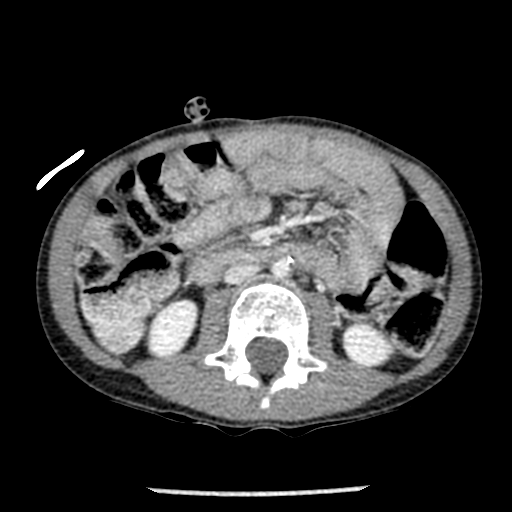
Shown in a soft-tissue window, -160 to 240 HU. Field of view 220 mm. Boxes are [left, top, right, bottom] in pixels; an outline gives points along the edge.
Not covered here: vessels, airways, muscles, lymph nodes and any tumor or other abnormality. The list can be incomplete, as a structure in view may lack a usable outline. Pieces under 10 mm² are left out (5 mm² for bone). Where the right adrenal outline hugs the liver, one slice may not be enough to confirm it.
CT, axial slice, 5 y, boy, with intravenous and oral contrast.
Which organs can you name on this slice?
Large intestine, right kidney, small intestine, duodenum, spinal canal and left kidney.
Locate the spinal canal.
At [248, 340, 285, 372].
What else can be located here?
- Large intestine: outline 207,139 224,144 235,169 212,166 201,173 195,183 203,199 200,211 166,232 166,239 180,248 177,285 153,308 135,344 125,353 112,353 95,336 83,312 74,269 83,226 106,187 126,167 166,148; outline 411,199 421,199 427,204 449,248 443,322 437,338 422,357 412,357 403,352 392,336 377,325 343,320 333,302 334,296 340,293 359,293 378,274 386,257 390,233 404,203
- Right kidney: [149, 301, 197, 356]
- Small intestine: outline 254,129 298,132 347,144 385,159 396,171 404,198 385,235 380,266 357,290 333,293 322,280 296,267 307,257 305,246 310,243 339,256 325,231 344,222 349,215 345,206 308,190 295,189 274,195 270,199 271,214 267,219 198,248 185,249 171,238 206,208 207,200 200,189 204,175 215,169 232,174 237,171 237,164 224,138
- Duodenum: outline 287,244 301,244 304,249 303,257 300,260 293,256 278,256 265,260 246,259 236,261 229,264 210,283 196,284 192,281 192,264 194,260 203,253 209,252 213,254 240,249 263,250
- Left kidney: [342, 324, 391, 365]
- Skeleton: outline 265,283 285,288 299,299 307,318 309,352 327,362 325,370 309,372 305,382 299,383 296,388 284,387 271,392 274,382 285,375 283,368 288,358 287,346 275,337 256,335 245,346 244,353 250,365 248,373 258,382 255,387 238,384 235,378 229,380 223,368 205,362 207,355 225,345 231,311 241,293; [262, 399, 268, 407]
- Outer skin contour: outline 286,115 332,120 367,132 423,162 450,189 473,232 482,278 477,322 458,362 433,387 395,410 349,423 293,429 205,425 183,417 135,409 89,387 65,366 52,348 37,304 36,270 40,245 49,220 64,194 83,172 98,161 173,124 203,122 223,116 263,118